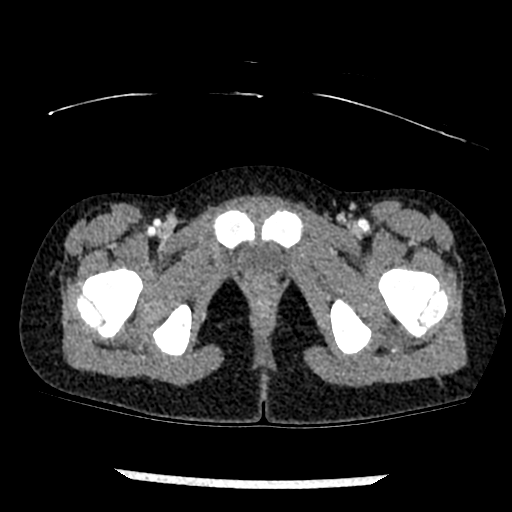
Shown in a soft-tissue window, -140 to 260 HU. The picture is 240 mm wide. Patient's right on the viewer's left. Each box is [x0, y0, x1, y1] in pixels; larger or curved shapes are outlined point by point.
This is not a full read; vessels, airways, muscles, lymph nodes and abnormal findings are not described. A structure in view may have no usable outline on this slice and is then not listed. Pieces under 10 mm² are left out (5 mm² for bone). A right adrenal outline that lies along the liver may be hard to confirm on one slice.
Axial CT, female, 5 years old, IV contrast given.
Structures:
- Bladder: [237, 242, 284, 281]
- Rectum: [254, 305, 271, 335]
- Uterus with cervix: [248, 282, 276, 304]
- Upper right femur: outline 122,270 134,272 141,282 141,289 132,310 117,331 111,336 104,336 83,318 79,309 78,298 83,293 85,282 92,276
- Upper left femur: outline 391,270 431,274 437,280 438,288 445,294 446,308 443,315 420,335 413,335 402,324 387,306 380,291 381,278
- Remaining bones: [153, 304, 191, 355]; [214, 210, 254, 248]; [261, 210, 302, 247]; [329, 299, 371, 353]
- Body surface (skin): outline 250,165 289,168 345,190 423,190 445,199 465,216 481,238 495,268 503,297 503,316 487,362 464,397 438,409 353,425 219,427 153,419 69,395 38,376 28,362 20,340 22,297 40,245 66,210 100,194 168,193 214,172